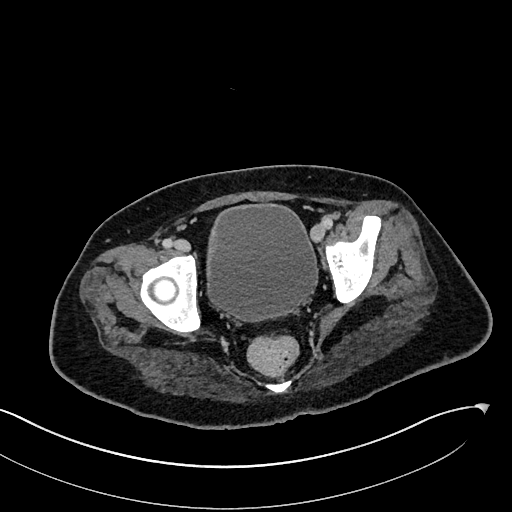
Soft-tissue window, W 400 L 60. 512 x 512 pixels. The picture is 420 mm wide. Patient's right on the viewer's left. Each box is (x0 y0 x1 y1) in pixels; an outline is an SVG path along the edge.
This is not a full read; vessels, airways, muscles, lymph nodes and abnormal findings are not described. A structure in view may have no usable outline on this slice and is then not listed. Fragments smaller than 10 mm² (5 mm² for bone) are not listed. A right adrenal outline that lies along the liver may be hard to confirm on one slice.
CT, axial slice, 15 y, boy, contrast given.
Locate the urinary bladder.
Outline M252 203L281 204L297 214L315 254L317 281L313 291L289 313L260 321H242L219 308L208 297L207 248L218 214L226 208Z.
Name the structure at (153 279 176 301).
Right femoral head.
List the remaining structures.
- Rectum: (246 335 299 377)
- Other bones: outline M189 255L195 262V305L200 322L196 329L182 332L168 327L157 318L142 301L140 291L143 276L147 271L174 257Z with a hole M161 278L170 279L177 288L175 296L168 302H160L152 294L153 284Z; outline M288 381L290 383L289 385L282 391L277 392L267 387L268 384L276 385Z; outline M367 215H375L380 219L372 272L365 287L355 298L349 302H341L336 296V288L326 257V247L337 242L355 241L361 232L363 219Z
- Skin surface: outline M280 164L340 168L376 176L401 188L442 236L485 298L491 312V330L485 342L466 357L391 385L349 405L262 427L237 429H196L144 417L81 391L55 370L50 360L49 336L56 298L89 238L107 218L139 198L181 180Z